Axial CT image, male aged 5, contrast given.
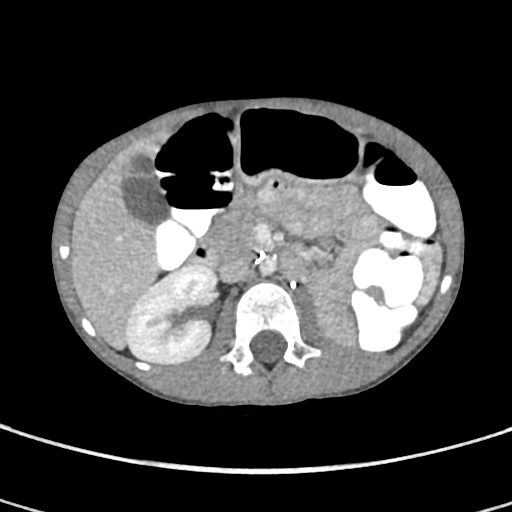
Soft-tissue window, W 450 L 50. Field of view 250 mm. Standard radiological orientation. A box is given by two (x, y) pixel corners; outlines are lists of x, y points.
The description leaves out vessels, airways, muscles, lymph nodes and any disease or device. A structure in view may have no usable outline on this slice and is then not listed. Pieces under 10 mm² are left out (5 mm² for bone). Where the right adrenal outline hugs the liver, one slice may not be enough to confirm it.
On this slice:
[{"structure": "liver", "location": ["outline (165, 128) (172, 130) (154, 154) (136, 149) (127, 154) (120, 164) (119, 187) (123, 209) (133, 220) (154, 226) (157, 275) (133, 304) (124, 326) (126, 345) (117, 350) (100, 335) (76, 293) (71, 265) (74, 221) (85, 192) (99, 172) (130, 144)"]},
{"structure": "gallbladder", "location": ["outline (136, 151) (144, 151) (151, 156) (153, 169) (158, 175) (157, 185) (170, 210) (170, 216) (157, 224) (150, 224) (133, 218) (128, 214) (123, 204) (121, 166) (125, 158)"]},
{"structure": "right kidney", "location": ["outline (190, 264) (201, 264) (214, 272) (217, 280) (213, 298) (207, 305) (194, 304) (172, 313) (169, 320) (175, 328) (189, 321) (205, 320) (210, 328) (207, 344) (197, 356) (185, 362) (160, 364) (140, 359) (131, 351) (125, 335) (126, 324) (135, 304) (156, 283)"]},
{"structure": "large bowel", "location": ["outline (214, 109) (227, 110) (235, 119) (235, 202) (207, 230) (179, 267) (162, 272) (158, 265) (156, 227) (169, 220) (172, 211) (158, 183) (160, 176) (153, 159) (166, 138) (185, 120)", "outline (366, 137) (384, 143) (411, 166) (429, 192) (436, 212) (436, 230) (421, 243) (419, 252) (423, 282) (413, 301) (418, 311) (417, 318) (402, 332) (400, 342) (384, 351) (365, 350) (359, 346) (356, 316) (350, 302) (354, 288) (354, 262) (360, 252) (379, 243) (382, 226) (388, 221) (372, 209) (360, 187) (352, 181) (360, 168) (363, 139)"]},
{"structure": "duodenum", "location": ["outline (225, 216) (233, 217) (236, 223) (236, 237) (238, 244) (237, 256) (224, 261) (214, 269) (199, 262) (186, 263) (186, 260) (201, 239) (218, 220)"]},
{"structure": "stomach", "location": ["outline (248, 105) (299, 108) (347, 124) (361, 136) (361, 155) (356, 173) (347, 180) (332, 183) (305, 183) (269, 175) (258, 185) (246, 184) (237, 167) (236, 130) (237, 113)"]},
{"structure": "pancreas", "location": ["outline (240, 215) (250, 216) (254, 219) (252, 234) (260, 247) (258, 252) (250, 259) (242, 258) (240, 256) (237, 225) (237, 217)"]},
{"structure": "small bowel", "location": ["outline (271, 176) (308, 185) (350, 182) (359, 188) (371, 211) (386, 220) (379, 229) (377, 243) (362, 248) (350, 269) (352, 287) (348, 301) (355, 319) (356, 347) (337, 343) (322, 331) (315, 302) (304, 284) (298, 279) (284, 277) (280, 270) (283, 250) (297, 254) (313, 268) (331, 266) (341, 255) (344, 241) (331, 232) (303, 239) (283, 229) (257, 209) (248, 207) (246, 193)", "(420, 233)-(436, 268)"]},
{"structure": "vertebral canal", "location": ["outline (268, 330) (280, 333) (285, 338) (287, 343) (282, 355) (277, 360) (270, 363) (260, 361) (253, 354) (249, 345) (254, 335) (258, 332)"]},
{"structure": "spleen", "location": ["outline (437, 243) (441, 248) (442, 254) (437, 281) (427, 303) (423, 307) (418, 308) (415, 304) (415, 300) (424, 283) (427, 262) (434, 246)"]},
{"structure": "bone", "location": ["(60, 246)-(68, 258)", "(82, 318)-(95, 335)", "(136, 362)-(149, 370)", "outline (261, 283) (274, 284) (289, 295) (298, 318) (302, 342) (310, 348) (319, 350) (320, 354) (306, 358) (302, 367) (290, 363) (284, 359) (288, 343) (283, 334) (276, 329) (263, 328) (253, 335) (249, 342) (252, 360) (247, 366) (251, 372) (244, 375) (234, 369) (231, 361) (221, 358) (234, 347) (238, 303) (250, 288)", "(441, 276)-(451, 292)"]},
{"structure": "body surface (skin)", "location": ["outline (269, 98) (311, 98) (355, 108) (408, 134) (439, 163) (453, 186) (463, 218) (463, 269) (457, 294) (447, 316) (425, 346) (390, 377) (358, 393) (275, 407) (200, 407) (164, 401) (99, 359) (70, 322) (58, 294) (52, 266) (52, 226) (58, 203) (73, 172) (91, 152) (147, 120) (200, 104)"]}]